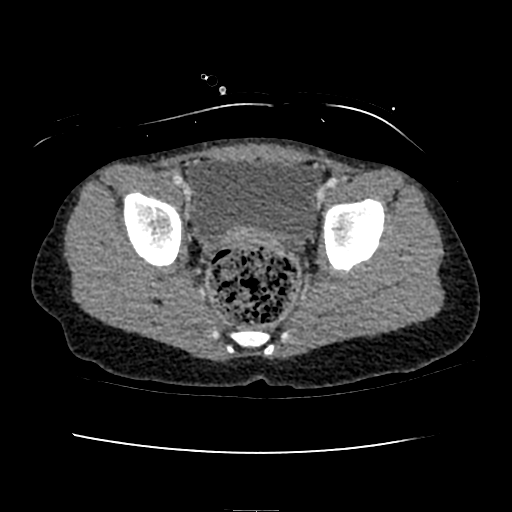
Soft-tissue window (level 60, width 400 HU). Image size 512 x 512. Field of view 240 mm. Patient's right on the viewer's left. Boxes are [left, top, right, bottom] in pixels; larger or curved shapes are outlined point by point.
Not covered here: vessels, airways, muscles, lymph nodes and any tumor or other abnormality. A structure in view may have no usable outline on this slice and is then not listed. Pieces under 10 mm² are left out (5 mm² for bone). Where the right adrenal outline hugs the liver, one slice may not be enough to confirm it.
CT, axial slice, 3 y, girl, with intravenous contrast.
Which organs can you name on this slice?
Bladder, rectum and uterus with cervix.
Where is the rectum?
Outline 245,239 262,240 283,250 297,262 301,272 301,284 293,307 282,320 271,326 239,328 228,325 216,313 207,295 205,274 212,256 224,246.
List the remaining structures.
Bladder: outline 226,159 282,160 318,170 321,180 315,192 316,220 306,239 290,244 254,227 241,227 210,239 198,238 192,226 194,195 187,169 195,162
Uterus with cervix: [223, 229, 260, 242]
Bone: outline 136,192 171,206 179,217 180,244 178,252 170,264 158,266 148,262 138,254 129,238 124,220 124,201 127,195; [232, 331, 268, 345]; outline 367,199 379,202 383,208 383,229 378,245 366,260 353,265 348,270 336,269 330,263 325,249 326,214 333,206 362,202
Body surface (skin): outline 246,137 303,142 391,166 421,183 448,216 475,273 479,311 464,343 447,357 415,371 323,389 290,389 264,384 232,388 173,386 119,377 78,356 68,345 55,320 37,301 32,289 37,254 66,197 86,177 115,160 209,140